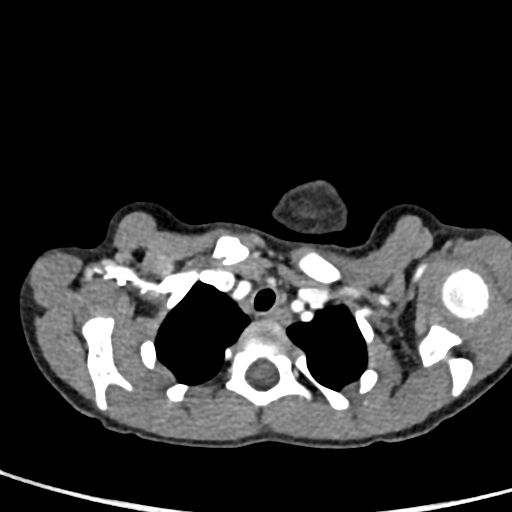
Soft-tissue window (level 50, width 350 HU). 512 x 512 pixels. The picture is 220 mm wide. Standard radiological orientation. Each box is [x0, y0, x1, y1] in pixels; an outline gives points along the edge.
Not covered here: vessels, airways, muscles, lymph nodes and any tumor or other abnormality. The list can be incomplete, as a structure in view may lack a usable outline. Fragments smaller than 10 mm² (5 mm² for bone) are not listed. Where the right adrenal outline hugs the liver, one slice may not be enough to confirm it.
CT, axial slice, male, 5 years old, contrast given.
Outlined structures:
[{"structure": "vertebral canal", "location": ["[247, 361, 277, 389]"]},
{"structure": "right lung", "location": ["outline 199,282 224,294 248,321 235,340 224,347 221,364 210,377 196,383 183,383 158,356 156,341 170,313"]},
{"structure": "left lung", "location": ["outline 341,305 348,310 363,338 367,359 365,368 356,379 339,389 332,389 312,375 305,352 291,340 287,330 298,322 310,322 320,310"]},
{"structure": "esophagus", "location": ["[272, 308, 292, 326]"]},
{"structure": "bone", "location": ["outline 97,317 111,318 113,320 113,327 110,334 113,365 117,372 131,386 131,389 127,389 119,384 109,383 104,390 106,404 104,409 102,409 96,401 95,387 87,365 89,347 82,330 88,321", "[141, 341, 155, 368]", "outline 193,271 198,275 197,278 185,294 172,307 169,308 167,306 167,302 172,293 181,286 187,276", "[167, 384, 186, 401]", "[213, 236, 248, 265]", "outline 251,340 255,340 263,345 273,346 276,350 275,355 285,356 290,362 290,370 295,381 306,390 309,396 286,394 266,404 257,405 240,393 229,389 226,384 232,378 234,358 246,348 with a hole 259,356 269,358 277,366 280,373 278,384 266,392 254,390 243,378 248,365", "[226, 350, 230, 357]", "outline 302,355 305,358 306,368 313,380 320,386 337,392 343,396 348,403 345,408 336,409 333,407 324,393 296,365 296,361", "[300, 253, 339, 283]", "[356, 313, 373, 342]", "[360, 370, 376, 393]", "outline 434,325 442,327 452,334 454,334 460,339 460,342 451,346 441,359 428,366 425,366 420,353 420,345 428,335 432,326", "[443, 269, 488, 317]", "[449, 358, 472, 395]"]},
{"structure": "body surface (skin)", "location": ["outline 309,183 323,184 338,195 345,211 343,232 351,239 362,236 382,214 400,205 417,206 455,225 483,228 510,236 510,375 430,431 402,441 349,449 259,443 217,450 188,450 155,445 103,426 69,404 42,374 24,336 19,299 28,271 43,254 56,248 93,243 120,210 139,202 157,204 194,222 267,226 273,221 283,197 294,188"]}]